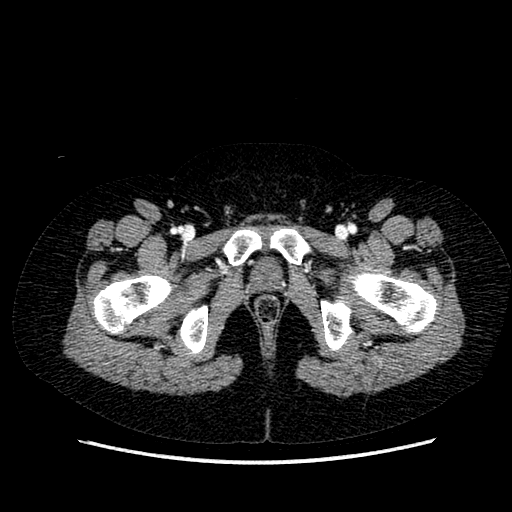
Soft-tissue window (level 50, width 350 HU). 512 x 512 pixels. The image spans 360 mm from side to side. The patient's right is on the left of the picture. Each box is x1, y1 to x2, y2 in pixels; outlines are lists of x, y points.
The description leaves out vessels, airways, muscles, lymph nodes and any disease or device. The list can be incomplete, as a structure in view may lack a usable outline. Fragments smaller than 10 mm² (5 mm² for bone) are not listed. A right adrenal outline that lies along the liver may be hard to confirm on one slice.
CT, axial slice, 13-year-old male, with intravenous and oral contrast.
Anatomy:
Urinary bladder at x1=256 y1=257 x2=279 y2=273. Rectum: x1=254 y1=294 x2=280 y2=327. The prostate is at outline [252, 270, 255, 270, 265, 276, 276, 277, 277, 280, 275, 284, 270, 287, 264, 285, 251, 277]. Right proximal femur: outline [145, 276, 156, 276, 166, 281, 169, 285, 166, 296, 135, 317, 120, 331, 113, 333, 106, 330, 94, 314, 96, 296, 112, 283]. Left proximal femur at outline [363, 274, 380, 274, 418, 284, 435, 300, 431, 321, 420, 331, 414, 333, 408, 331, 394, 317, 360, 294, 351, 283, 354, 276]. The other bones are at x1=180 y1=307 x2=207 y2=353; x1=224 y1=230 x2=261 y2=265; x1=270 y1=229 x2=307 y2=263; x1=321 y1=302 x2=351 y2=349. The skin surface is at outline [244, 142, 315, 146, 366, 174, 399, 176, 438, 186, 455, 195, 481, 218, 510, 262, 510, 295, 491, 354, 474, 383, 416, 419, 362, 437, 313, 445, 203, 445, 152, 437, 112, 423, 68, 399, 28, 368, 12, 329, 14, 297, 28, 255, 52, 219, 76, 197, 96, 186, 131, 176, 171, 174, 205, 150].